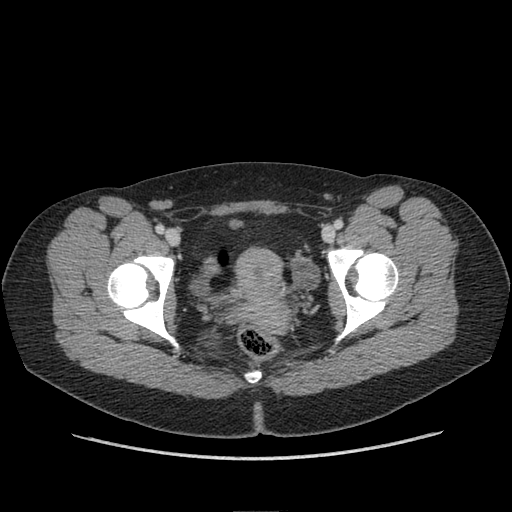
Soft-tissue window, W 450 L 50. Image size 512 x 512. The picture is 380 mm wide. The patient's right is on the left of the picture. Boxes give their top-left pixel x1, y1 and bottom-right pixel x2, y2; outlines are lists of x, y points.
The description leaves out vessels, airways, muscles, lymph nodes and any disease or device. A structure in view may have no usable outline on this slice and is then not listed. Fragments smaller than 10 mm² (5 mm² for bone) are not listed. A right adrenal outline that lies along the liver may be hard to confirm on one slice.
Axial CT, girl aged 15, IV and oral contrast given.
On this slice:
The right femoral head is at x1=108 y1=264 x2=147 y2=306. The large intestine is at x1=218 y1=250 x2=228 y2=266. The uterus and cervix are at x1=235 y1=246 x2=281 y2=290. Rectum: x1=237 y1=326 x2=279 y2=361. The left femoral head is at x1=356 y1=253 x2=397 y2=300. Other bones at outline [152, 255, 168, 257, 173, 262, 172, 274, 163, 301, 163, 322, 165, 330, 175, 341, 177, 347, 159, 334, 130, 321, 123, 314, 124, 310, 128, 307, 137, 306, 139, 308, 148, 302, 155, 302, 159, 298, 159, 282, 147, 267, 143, 264, 138, 265, 134, 261, 139, 256]; x1=245 y1=371 x2=261 y2=383; outline [343, 248, 360, 249, 363, 253, 350, 265, 344, 277, 344, 285, 348, 294, 352, 297, 362, 296, 370, 300, 380, 300, 385, 302, 385, 304, 383, 309, 377, 314, 337, 340, 336, 339, 346, 326, 347, 310, 342, 292, 330, 266, 328, 254, 332, 250]. The skin surface is at outline [231, 162, 287, 162, 358, 176, 404, 176, 436, 184, 461, 198, 487, 228, 510, 275, 509, 297, 488, 358, 455, 381, 368, 423, 318, 435, 256, 435, 243, 439, 192, 437, 144, 427, 83, 403, 32, 373, 18, 349, 1, 293, 1, 276, 28, 225, 51, 205, 81, 192, 128, 186, 181, 170].